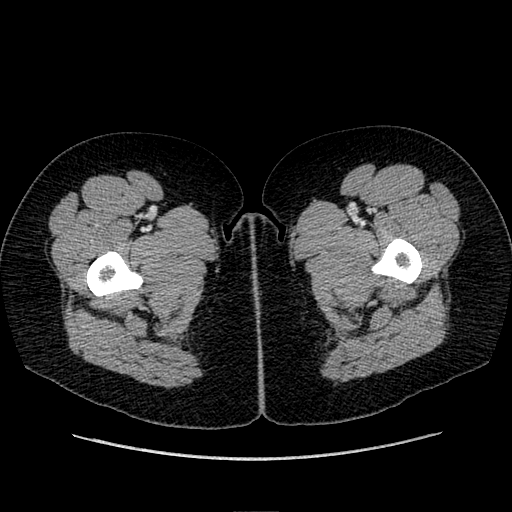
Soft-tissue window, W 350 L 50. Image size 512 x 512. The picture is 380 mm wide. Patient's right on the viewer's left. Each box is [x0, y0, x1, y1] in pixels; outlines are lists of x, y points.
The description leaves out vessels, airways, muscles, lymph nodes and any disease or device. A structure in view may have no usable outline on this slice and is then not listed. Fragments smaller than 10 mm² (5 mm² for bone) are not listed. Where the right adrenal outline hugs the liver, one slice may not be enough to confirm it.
CT, axial slice, girl aged 15, with intravenous and oral contrast.
Outlined structures:
Right proximal femur: outline 110,251 117,253 125,266 131,272 140,277 141,284 137,287 117,289 101,295 96,295 87,284 88,270 94,261. The left proximal femur is at outline 396,238 402,239 411,244 418,252 421,260 421,268 419,273 410,283 407,283 393,275 377,273 373,269 383,257 387,246. Skin surface at outline 379,125 424,132 456,151 479,176 510,231 510,293 493,349 480,367 414,395 390,409 352,421 329,425 283,425 258,419 228,429 183,429 148,423 92,403 37,375 26,365 14,338 1,292 1,238 30,185 60,153 89,138 116,132 147,132 181,138 205,148 220,159 237,180 245,207 258,210 262,206 264,186 271,171 292,149 331,132.